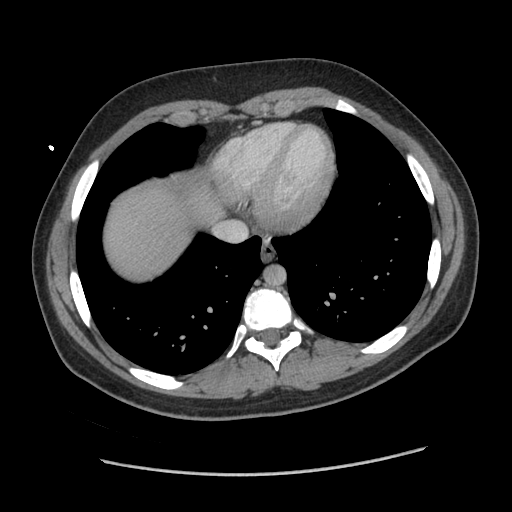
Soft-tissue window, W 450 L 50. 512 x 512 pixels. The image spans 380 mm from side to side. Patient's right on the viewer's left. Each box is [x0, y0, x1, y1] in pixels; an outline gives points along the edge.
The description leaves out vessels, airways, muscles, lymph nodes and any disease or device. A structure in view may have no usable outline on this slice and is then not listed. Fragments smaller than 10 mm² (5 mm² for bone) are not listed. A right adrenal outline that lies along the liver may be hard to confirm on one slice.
Axial CT, 16 y, male, contrast-enhanced.
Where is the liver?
Outline 162,178 172,179 185,189 199,192 203,197 205,216 198,221 168,267 153,277 133,279 116,268 106,251 106,222 119,196.
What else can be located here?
Spinal canal: outline 270,329 274,329 279,332 278,341 275,344 266,344 261,339 262,334 266,330
Right lung: outline 157,122 176,128 198,126 203,129 203,137 195,147 189,165 162,175 150,174 122,189 110,200 100,235 101,251 109,269 128,284 149,284 171,269 201,234 227,244 237,244 246,251 259,252 259,274 245,294 239,320 227,346 206,365 175,375 135,363 105,339 90,311 76,260 80,213 98,173 119,146 with a hole 209,305 214,309 211,314 205,310 with a hole 181,333 186,335 185,340 178,338 with a hole 184,341 186,348 181,352 179,346
Left lung: outline 327,108 366,122 388,140 407,165 429,214 431,243 421,294 396,325 367,341 331,337 301,317 290,298 288,272 278,260 272,244 273,239 291,236 312,222 326,204 340,175 334,134 324,116 with a hole 329,291 334,291 336,298 325,306 323,301
Heart: outline 275,120 302,120 321,127 331,144 335,168 323,201 303,226 288,233 267,234 248,224 226,201 214,180 212,163 217,151 232,136 249,126
Esophagus: [261, 246, 273, 260]
Bones: outline 72,273 75,273 77,275 83,291 87,308 89,311 88,325 84,322 79,314 71,293 70,276; outline 94,162 97,162 97,170 95,176 78,214 74,218 72,218 71,206 76,187 83,173; outline 133,368 170,376 176,382 180,382 181,385 173,389 160,388 137,378 131,372; outline 241,325 245,326 246,330 236,349 230,356 228,356 228,353 234,345 237,330; outline 261,289 273,290 284,298 291,313 291,318 288,322 280,327 266,327 258,330 252,328 246,322 244,319 244,311 247,299 254,292; outline 294,331 299,333 301,340 297,345 285,353 281,358 277,369 275,369 273,364 262,355 250,351 245,344 245,342 252,337 256,341 263,342 263,346 266,349 275,349 280,346 282,340 287,338 290,333; [294, 320, 304, 329]; [336, 100, 354, 112]; outline 398,327 404,327 405,332 399,340 391,347 379,353 365,353 362,351 378,339; outline 408,156 411,156 426,173 433,193 432,202 428,201 422,193 408,163; outline 435,240 437,240 440,247 440,265 437,279 432,286 428,278 428,261 432,244
Skin surface: outline 283,58 329,60 363,73 410,110 451,156 471,192 479,230 477,275 467,315 452,336 397,375 362,393 314,409 267,417 198,421 160,415 120,401 67,367 44,321 34,286 32,244 46,198 89,121 124,89 177,70